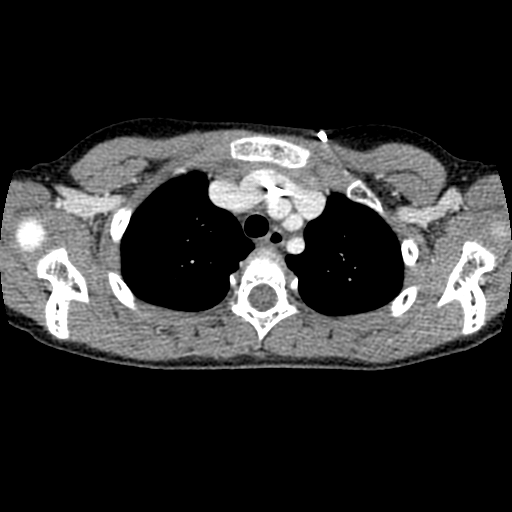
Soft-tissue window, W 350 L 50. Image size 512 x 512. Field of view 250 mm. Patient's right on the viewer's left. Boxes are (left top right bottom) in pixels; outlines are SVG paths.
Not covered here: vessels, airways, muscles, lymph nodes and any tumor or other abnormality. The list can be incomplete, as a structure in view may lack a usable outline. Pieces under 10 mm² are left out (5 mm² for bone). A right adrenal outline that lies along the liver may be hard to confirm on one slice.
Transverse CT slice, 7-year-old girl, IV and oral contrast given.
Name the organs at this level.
Vertebral canal, right lung, left lung and esophagus.
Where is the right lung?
Outline M192 171L206 176L209 199L237 217L242 233L254 241L253 249L229 276L225 297L202 311L175 310L148 303L132 292L121 272L120 243L135 210L160 185Z.
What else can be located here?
- Vertebral canal: outline M261 284H266L270 286L275 292L277 300L275 305L270 309L257 310L253 309L249 304V295L251 290L255 286Z
- Left lung: outline M333 194H341L375 212L392 231L399 245L403 263L401 287L389 301L374 309L341 315L317 311L302 299L298 277L286 262L288 255L300 254L304 250L306 226L323 212Z
- Esophagus: outline M277 228L285 236V245L280 251L268 247H256L254 241L257 238H262Z
- Bone: outline M34 221L43 232L42 237L32 247L25 248L21 244L18 236L19 230L27 222Z; outline M60 248L66 251L69 262L82 277L88 298L86 301L76 298L65 300L67 303L66 327L68 333L64 338L58 337L49 329L45 308L53 287L48 279L39 277L37 273L40 261L53 250Z; outline M111 273L116 274L128 288L132 298L131 307L120 301L114 293L109 279V275Z; (110 210 130 239); outline M253 137L272 138L288 142L294 146L308 150L309 155L306 158L305 163L299 167H288L272 159L250 160L232 156L231 144L235 140L239 138Z; outline M258 259L260 261L264 259L270 264H275L280 269L285 281L283 286L286 293L285 299L294 309L291 314L276 322L265 333L263 338L256 337L258 332L255 327L232 309L238 303L237 292L242 283V277L245 271L252 261Z with a hole M260 282L268 283L275 290L278 297L277 304L265 312L256 311L248 305L246 300L251 288Z; outline M358 184L364 189L369 190L377 198L381 206V211L377 210L363 201H357L356 198H351L349 194H346L347 190L349 191Z; outline M411 287L415 288L414 300L410 306L400 315H395L393 309V302L404 290Z; (401 240 418 265); outline M466 242H475L494 257L492 268L483 272L477 281L485 299L483 322L477 329L468 333L463 331L465 314L462 302L458 297L441 305L438 304L447 287L449 277L460 260L463 246Z
- Body surface (skin): outline M141 117L240 121L307 128L389 124L417 132L458 156L489 166L495 172L510 208V302L498 329L487 340L465 351L375 371L148 369L89 359L36 340L12 322L1 302V208L10 186L22 170L59 156L96 130Z